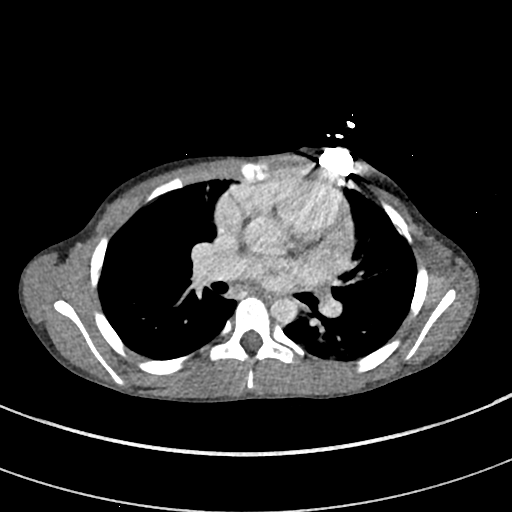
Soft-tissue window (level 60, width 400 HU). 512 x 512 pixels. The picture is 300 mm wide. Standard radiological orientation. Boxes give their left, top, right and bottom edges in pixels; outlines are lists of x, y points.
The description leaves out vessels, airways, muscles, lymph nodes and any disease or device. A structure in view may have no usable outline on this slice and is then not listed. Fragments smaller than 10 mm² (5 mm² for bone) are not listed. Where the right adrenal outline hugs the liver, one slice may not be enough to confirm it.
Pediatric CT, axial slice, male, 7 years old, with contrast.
Anatomy:
Right lung: outline (213, 180) (227, 184) (212, 206) (210, 222) (215, 235) (211, 240) (199, 241) (191, 247) (190, 283) (175, 305) (179, 305) (192, 290) (200, 301) (205, 288) (211, 289) (215, 282) (223, 282) (227, 288) (220, 295) (234, 301) (235, 307) (217, 334) (192, 351) (169, 359) (144, 355) (122, 340) (102, 307) (98, 283) (108, 244) (139, 210) (165, 194) (200, 183) (204, 183) (208, 192). The heart is at outline (276, 178) (325, 184) (337, 190) (348, 205) (353, 226) (349, 261) (339, 273) (319, 285) (284, 290) (257, 283) (239, 271) (220, 241) (215, 212) (221, 196) (241, 184). The spinal canal is at left=241, top=331, right=261, bottom=350. The esophagus is at left=252, top=287, right=276, bottom=299. The left lung is at outline (349, 190) (359, 193) (379, 208) (404, 239) (415, 261) (415, 285) (405, 316) (384, 343) (358, 355) (344, 353) (341, 347) (324, 356) (318, 351) (310, 351) (284, 331) (303, 318) (310, 328) (317, 330) (317, 339) (321, 342) (326, 332) (326, 321) (339, 317) (344, 310) (332, 289) (355, 284) (364, 278) (363, 269) (350, 279) (346, 278) (362, 260) (353, 256) (360, 238) (354, 209) (346, 194); left=297, top=292, right=317, bottom=310. Bones: outline (59, 300) (67, 303) (73, 309) (83, 325) (93, 346) (104, 362) (119, 378) (119, 382) (114, 379) (94, 354) (77, 325) (70, 318) (59, 312) (55, 308) (54, 305); outline (102, 240) (106, 241) (105, 251) (103, 255) (103, 260) (97, 272) (97, 279) (93, 283) (91, 276) (92, 257) (96, 247); outline (98, 314) (105, 318) (119, 338) (122, 346) (122, 353) (116, 351) (102, 335) (96, 323) (96, 316); left=141, top=358, right=182, bottom=374; left=151, top=179, right=181, bottom=197; outline (246, 298) (254, 298) (260, 301) (267, 313) (270, 331) (272, 332) (278, 326) (284, 335) (301, 350) (301, 353) (293, 350) (289, 362) (273, 357) (260, 359) (257, 354) (263, 343) (262, 338) (255, 330) (249, 329) (239, 339) (239, 343) (246, 355) (244, 359) (240, 360) (231, 357) (212, 358) (210, 355) (211, 350) (225, 343) (232, 336) (236, 326) (236, 311) (239, 304); left=223, top=323, right=229, bottom=333; left=242, top=164, right=264, bottom=180; left=248, top=375, right=251, bottom=385; outline (393, 342) (396, 342) (397, 346) (383, 361) (370, 369) (364, 371) (361, 371) (359, 369) (359, 363) (363, 358); left=386, top=206, right=408, bottom=236; outline (450, 290) (452, 290) (455, 294) (452, 302) (435, 319) (416, 349) (411, 354) (409, 354) (430, 316) (446, 293); left=412, top=270, right=427, bottom=312. Skin surface at outline (324, 146) (341, 146) (389, 177) (427, 220) (453, 241) (472, 263) (479, 284) (475, 312) (459, 341) (433, 364) (353, 397) (165, 403) (130, 397) (77, 375) (48, 351) (31, 328) (22, 311) (18, 292) (24, 268) (38, 253) (77, 232) (103, 200) (129, 178) (159, 164) (182, 158) (258, 156).